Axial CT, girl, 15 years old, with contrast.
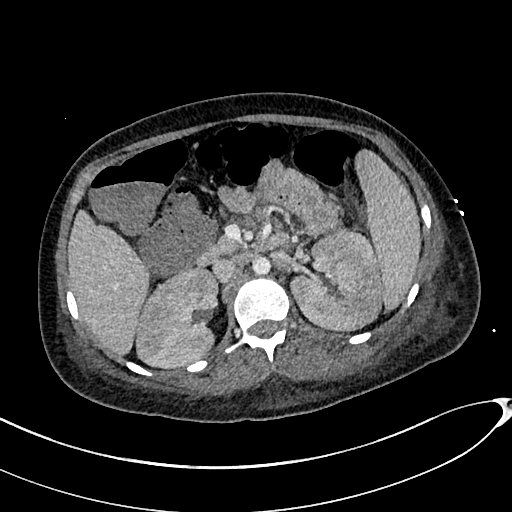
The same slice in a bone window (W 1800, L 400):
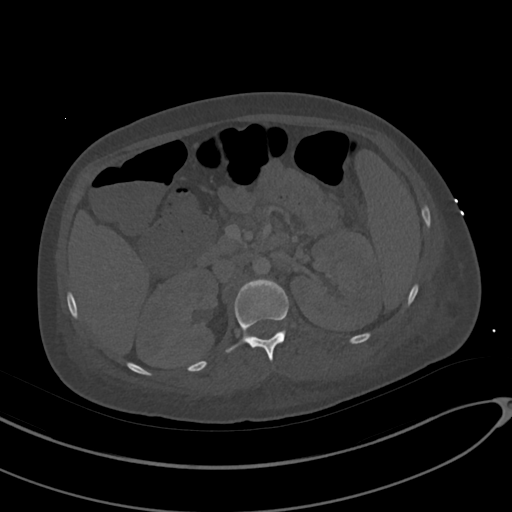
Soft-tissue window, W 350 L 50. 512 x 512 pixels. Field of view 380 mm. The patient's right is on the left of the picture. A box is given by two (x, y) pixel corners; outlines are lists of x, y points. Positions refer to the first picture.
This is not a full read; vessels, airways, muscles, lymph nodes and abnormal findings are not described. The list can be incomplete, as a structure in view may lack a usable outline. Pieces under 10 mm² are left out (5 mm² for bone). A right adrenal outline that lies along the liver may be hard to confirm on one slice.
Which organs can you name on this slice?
Liver, large intestine, right kidney, duodenum, small intestine, pancreas, spinal canal, left kidney and spleen.
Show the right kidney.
Outline (194, 267) (207, 269) (217, 282) (217, 305) (204, 310) (196, 309) (190, 315) (193, 324) (203, 322) (213, 332) (213, 345) (202, 358) (185, 367) (165, 369) (150, 366) (136, 353) (136, 329) (144, 304) (160, 284) (182, 270); 34.3 cm².
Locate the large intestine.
Outline (173, 138) (182, 138) (189, 148) (189, 159) (174, 182) (195, 194) (201, 209) (217, 222) (218, 227) (213, 242) (197, 254) (192, 264) (155, 278) (138, 252) (136, 238) (123, 234) (114, 224) (106, 223) (94, 214) (88, 203) (87, 189) (94, 175) (105, 166); outline (251, 121) (280, 124) (294, 139) (322, 128) (340, 129) (353, 136) (359, 144) (349, 160) (342, 186) (333, 189) (322, 185) (285, 157) (274, 157) (267, 163) (254, 186) (231, 185) (219, 175) (197, 165) (194, 148) (202, 137) (217, 128); 100.6 cm².
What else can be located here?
Liver: outline (82, 209) (96, 224) (113, 230) (121, 237) (147, 273) (148, 286) (135, 323) (132, 344) (124, 355) (112, 353) (95, 338) (84, 321) (70, 286) (68, 246) (76, 214); 42.9 cm²
Duodenum: outline (282, 231) (286, 232) (289, 236) (289, 239) (285, 243) (269, 251) (255, 255) (242, 266) (223, 258) (202, 267) (196, 263) (199, 255) (214, 244) (217, 244) (218, 251) (222, 255) (226, 255) (244, 246) (260, 242); 7.0 cm²
Small intestine: outline (275, 158) (335, 195) (343, 215) (344, 223) (340, 228) (316, 237) (305, 237) (301, 219) (268, 200) (263, 202) (265, 217) (256, 226) (249, 227) (224, 220) (218, 208) (217, 188) (221, 184) (227, 184) (233, 188) (243, 187) (251, 192) (259, 184) (264, 167); 29.2 cm²
Pancreas: outline (224, 234) (232, 239) (237, 240) (240, 243) (239, 246) (229, 252) (221, 252) (218, 241); 1.6 cm²
Spinal canal: outline (261, 319) (270, 319) (275, 323) (276, 329) (271, 336) (266, 338) (260, 338) (254, 334) (253, 327) (255, 323)
Left kidney: outline (343, 230) (357, 232) (368, 240) (377, 260) (382, 289) (379, 313) (369, 323) (352, 331) (327, 329) (311, 322) (301, 311) (289, 284) (293, 276) (302, 276) (329, 289) (334, 295) (338, 288) (325, 272) (312, 267) (314, 259) (310, 249) (323, 236); 36.4 cm²
Spleen: outline (361, 148) (376, 153) (398, 176) (409, 192) (418, 215) (420, 247) (417, 264) (403, 299) (391, 310) (384, 305) (382, 273) (368, 227) (366, 199) (354, 168) (356, 152); 33.9 cm²
Bones: outline (68, 292) (72, 294) (76, 302) (76, 318) (71, 314) (68, 308); (127, 362)-(151, 375); (187, 360)-(206, 371); outline (257, 279) (267, 279) (276, 283) (284, 291) (288, 301) (287, 313) (283, 319) (261, 318) (245, 330) (248, 335) (254, 335) (262, 339) (269, 339) (278, 331) (285, 331) (284, 340) (274, 347) (271, 360) (262, 347) (253, 348) (246, 342) (240, 342) (244, 331) (238, 322) (234, 310) (234, 303) (240, 288) (247, 282); (350, 333)-(370, 343); (407, 284)-(418, 305); (422, 206)-(430, 227)
Skin surface: outline (254, 92) (309, 94) (355, 106) (390, 124) (421, 151) (454, 198) (475, 252) (479, 271) (479, 307) (469, 334) (447, 356) (396, 381) (324, 409) (281, 419) (199, 423) (120, 411) (80, 395) (60, 378) (50, 363) (38, 314) (38, 257) (42, 231) (64, 177) (87, 148) (119, 128) (192, 102)